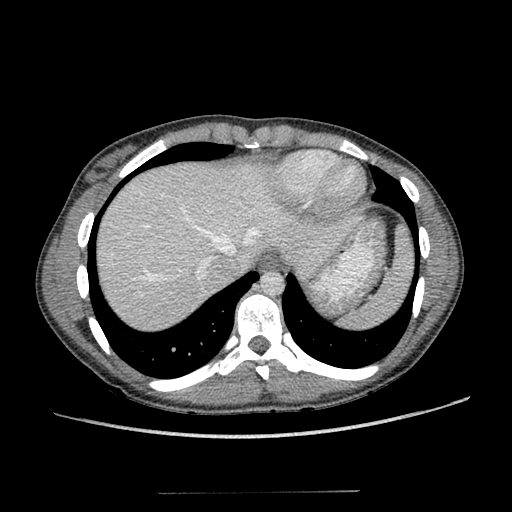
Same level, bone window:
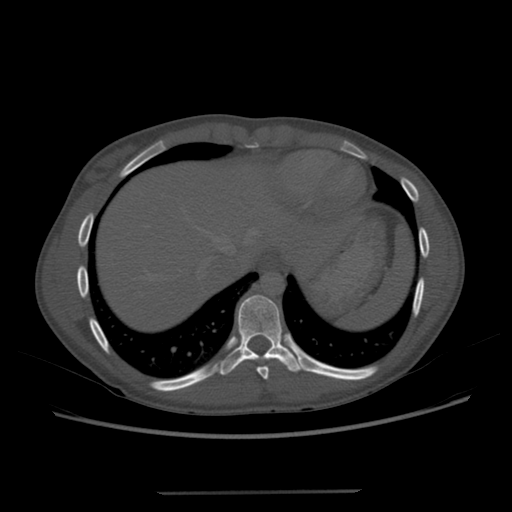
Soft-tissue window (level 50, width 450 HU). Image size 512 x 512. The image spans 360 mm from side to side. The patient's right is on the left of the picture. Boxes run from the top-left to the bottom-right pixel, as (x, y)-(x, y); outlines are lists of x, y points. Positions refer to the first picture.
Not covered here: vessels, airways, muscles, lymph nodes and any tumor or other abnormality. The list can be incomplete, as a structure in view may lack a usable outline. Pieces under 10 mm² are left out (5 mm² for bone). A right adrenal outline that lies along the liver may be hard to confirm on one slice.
Axial CT, 16-year-old girl, with intravenous and oral contrast.
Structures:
- Right breast: outline (197, 116) (222, 116) (229, 120) (227, 122) (203, 122) (166, 133) (135, 152) (105, 177) (74, 189) (74, 181) (80, 171) (97, 153) (110, 144) (148, 128)
- Right lung: outline (234, 284) (238, 284) (239, 289) (226, 338) (217, 349) (202, 350) (185, 369) (174, 375) (146, 373) (124, 359) (110, 342) (97, 314) (97, 307) (102, 302) (129, 329) (143, 334) (158, 334) (183, 323) (210, 299); outline (192, 143) (217, 144) (221, 146) (226, 146) (229, 148) (229, 150) (223, 155) (211, 157) (208, 159) (179, 159) (176, 161) (161, 163) (157, 165) (148, 165) (148, 163) (153, 158) (171, 148) (183, 144)
- Liver: outline (180, 163) (212, 167) (258, 166) (274, 199) (304, 220) (328, 223) (358, 207) (364, 206) (365, 211) (305, 279) (294, 271) (281, 253) (270, 248) (262, 252) (242, 275) (216, 290) (177, 323) (158, 330) (135, 329) (115, 312) (102, 289) (97, 265) (100, 225) (111, 203) (131, 179) (155, 168)
- Vertebral canal: (248, 336)-(270, 353)
- Esophagus: (258, 253)-(279, 270)
- Heart: outline (303, 149) (328, 150) (351, 158) (361, 165) (366, 186) (350, 208) (331, 218) (317, 219) (293, 211) (276, 196) (269, 180) (271, 167) (284, 156)
- Left lung: outline (290, 277) (295, 280) (313, 311) (335, 328) (353, 333) (373, 330) (390, 320) (408, 302) (411, 307) (405, 328) (385, 354) (364, 365) (344, 367) (318, 359) (297, 343) (286, 323) (282, 302); outline (375, 168) (394, 179) (399, 184) (411, 202) (415, 220) (413, 226) (410, 225) (406, 218) (397, 209) (387, 203) (375, 199) (374, 195) (377, 190) (373, 175) (373, 170)
- Stomach: outline (371, 214) (379, 215) (385, 228) (386, 254) (381, 274) (372, 290) (358, 305) (337, 316) (324, 317) (307, 301) (302, 291) (302, 283)
- Spleen: outline (402, 222) (411, 236) (413, 254) (412, 272) (402, 301) (386, 319) (372, 327) (347, 329) (336, 325) (342, 317) (362, 308) (379, 290) (387, 272) (392, 267) (396, 251) (396, 229)
- Bone: (76, 265)-(88, 297); (77, 213)-(93, 246); outline (90, 318) (93, 318) (99, 325) (108, 344) (108, 353) (102, 348) (94, 337) (89, 325); outline (160, 140) (163, 141) (163, 144) (165, 146) (163, 150) (150, 157) (127, 174) (123, 176) (120, 175) (121, 170) (128, 162) (142, 151); outline (256, 294) (269, 298) (277, 306) (280, 311) (281, 335) (288, 333) (308, 356) (336, 368) (353, 370) (374, 366) (376, 370) (360, 380) (338, 380) (303, 369) (290, 371) (275, 358) (259, 358) (244, 360) (224, 375) (216, 371) (179, 390) (166, 392) (152, 387) (151, 384) (158, 380) (180, 378) (203, 367) (208, 371) (215, 364) (219, 367) (219, 363) (240, 344) (241, 336) (237, 327) (237, 310) (240, 304) with a hole (259, 334) (271, 344) (261, 358) (247, 345) (252, 337); (227, 336)-(237, 348); (245, 142)-(258, 147); (256, 365)-(269, 379); outline (344, 140) (359, 148) (366, 155) (366, 158) (362, 159) (341, 150) (340, 147); outline (402, 177) (408, 179) (417, 188) (419, 194) (417, 201) (413, 201) (403, 188) (400, 181); (413, 278)-(424, 316); (419, 227)-(430, 257)
- Body surface (skin): outline (208, 114) (303, 118) (347, 128) (401, 155) (436, 190) (459, 235) (463, 278) (455, 305) (441, 330) (403, 375) (367, 395) (331, 407) (239, 412) (233, 415) (179, 413) (130, 399) (79, 361) (52, 330) (38, 304) (36, 271) (46, 239) (80, 172) (96, 154) (125, 136) (174, 120)